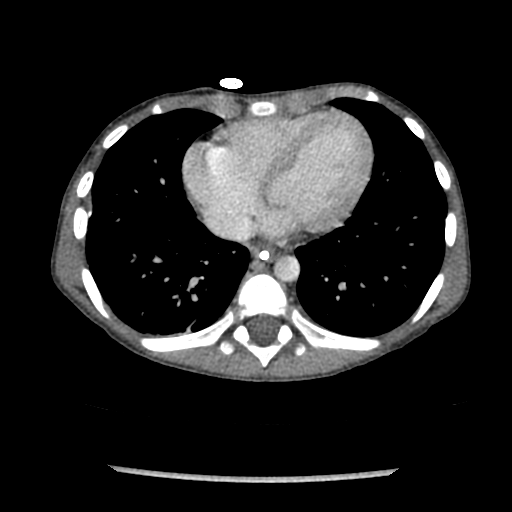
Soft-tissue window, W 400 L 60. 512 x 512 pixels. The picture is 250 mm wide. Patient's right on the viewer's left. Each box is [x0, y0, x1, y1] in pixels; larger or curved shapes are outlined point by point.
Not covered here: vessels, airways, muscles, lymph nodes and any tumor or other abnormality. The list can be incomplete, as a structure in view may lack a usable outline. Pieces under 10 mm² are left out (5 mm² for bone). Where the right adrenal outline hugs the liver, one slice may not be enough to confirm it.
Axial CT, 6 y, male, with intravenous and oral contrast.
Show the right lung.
Outline 184,109 207,112 216,116 219,122 200,133 183,153 179,168 181,189 195,219 212,235 235,242 247,250 247,267 226,307 208,325 195,330 193,326 197,319 194,318 182,331 140,331 114,312 90,270 86,239 94,212 92,186 104,156 129,130 151,116 with a hole 154,253 164,260 161,264 151,262 with a hole 192,275 204,276 194,289 199,298 197,302 193,302 184,290 with a hole 173,293 182,298 178,308 170,297.
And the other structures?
Heart: outline 330,107 353,116 365,129 372,145 367,182 355,209 344,222 318,237 295,244 228,240 205,226 190,206 182,180 184,155 197,139 230,122
Vertebral canal: [247, 313, 278, 346]
Esophagus: [254, 245, 275, 262]
Left lung: outline 338,98 374,102 399,118 421,141 445,196 443,257 437,273 407,318 374,335 349,335 324,326 307,312 297,291 302,266 296,250 346,225 374,168 376,154 368,130 355,115 333,103 with a hole 342,279 348,286 345,292 336,287
Bone: [73, 208, 90, 238]; [77, 172, 92, 196]; outline 85,269 89,272 93,279 100,295 102,307 107,316 103,315 98,310 86,290 82,279 82,272; [103, 126, 126, 147]; outline 229,312 231,312 233,316 231,323 220,334 218,338 209,345 202,345 171,351 155,351 147,348 143,344 143,341 145,339 176,337 179,335 198,332 216,324; [154, 106, 160, 113]; [220, 343, 232, 354]; outline 239,326 243,326 247,331 248,339 246,343 249,346 254,345 259,348 265,348 272,345 279,346 278,350 264,366 262,365 259,358 250,351 246,345 244,345 234,337 234,332; [238, 274, 285, 316]; [251, 102, 274, 115]; [278, 325, 291, 343]; outline 294,310 296,310 305,320 319,328 342,336 374,340 377,344 367,350 330,348 320,346 316,347 307,340 304,334 294,323 292,319 292,313; [297, 347, 304, 354]; [367, 93, 376, 100]; [405, 118, 423, 137]; outline 440,274 443,277 443,281 442,286 437,295 424,313 418,319 414,320 426,294 434,280; [435, 162, 450, 188]; [445, 214, 456, 245]
Body surface (skin): outline 316,84 357,84 386,96 416,116 447,157 463,204 471,262 469,287 461,304 452,313 408,343 334,375 275,383 236,381 169,367 131,351 89,319 58,288 50,260 64,193 86,153 117,118 153,98 206,86 230,92 266,93